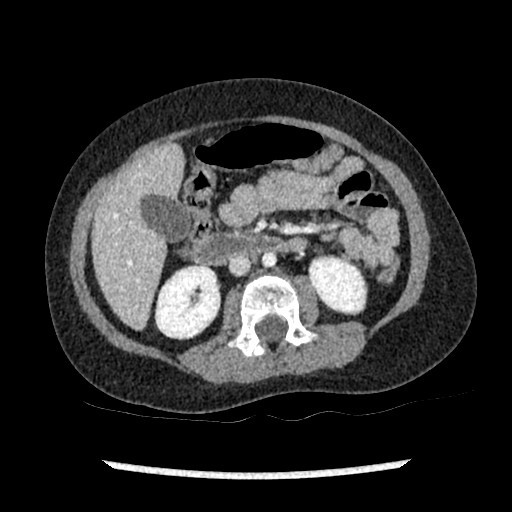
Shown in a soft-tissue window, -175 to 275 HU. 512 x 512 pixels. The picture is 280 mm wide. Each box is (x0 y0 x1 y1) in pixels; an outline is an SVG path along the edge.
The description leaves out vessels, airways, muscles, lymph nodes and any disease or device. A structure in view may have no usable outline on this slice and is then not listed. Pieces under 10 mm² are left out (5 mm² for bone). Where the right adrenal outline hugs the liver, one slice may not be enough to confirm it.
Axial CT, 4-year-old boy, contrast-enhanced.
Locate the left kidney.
Outline M319 254H329L341 258L351 263L361 273L366 284V303L360 313L356 315L341 313L327 306L321 299L309 276L310 264Z.
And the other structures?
- Liver: outline M166 142L180 145L185 166L175 197L149 191L138 198L140 219L165 242L167 250L147 322L143 329L137 330L117 316L102 292L94 271L90 230L108 184L137 158Z
- Gallbladder: (139 193 189 242)
- Duodenum: (193 233 288 265)
- Small intestine: outline M351 155L364 159L375 179L373 188L387 196L390 206L400 213L399 242L392 247L395 253L387 266L370 277L364 275L360 259H346L339 255L338 240L342 226L357 228L363 237L372 231L335 209L314 207L266 211L258 213L253 221L242 226L226 225L218 215V204L241 182L256 183L264 172L274 168L322 176Z; (286 236 308 251)
- Large intestine: outline M262 121L315 130L330 141L341 144L344 154L330 171L321 174L303 172L288 163L271 164L245 172L217 169L215 190L209 200L212 227L192 244V261L181 259L172 250L190 233L192 218L182 200L181 190L192 165L193 146L210 144L229 130Z; outline M397 255L400 258V263L393 284L389 287L379 284L376 280L378 273L389 267L392 264L395 256Z
- Right kidney: outline M186 266H205L214 272L220 302L215 317L206 328L193 337L174 339L165 335L156 324V303L162 286L177 271Z
- Bones: outline M268 275L276 276L289 283L297 297L299 321L306 330L315 335L309 341L294 345L285 338L289 327L287 320L276 312L270 311L254 325V331L259 340L258 344L263 352L260 355L253 353L247 356L235 344L242 328V298L248 284Z
- Skin surface: outline M236 78L291 80L347 96L393 125L427 164L467 240L475 268L476 298L471 320L461 340L446 357L419 377L376 393L294 392L215 413L179 414L111 397L86 380L68 359L50 314L45 243L54 203L70 168L106 127L141 104L187 86Z